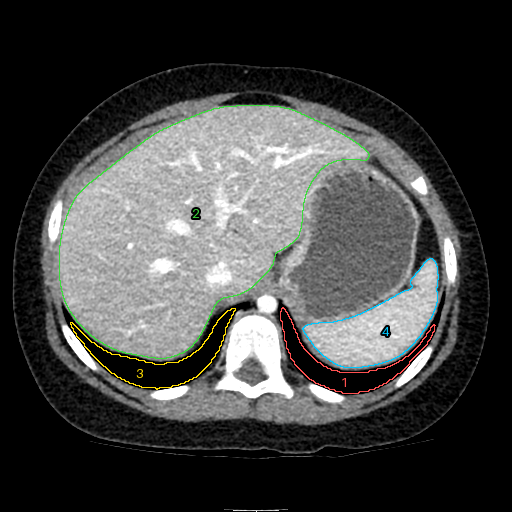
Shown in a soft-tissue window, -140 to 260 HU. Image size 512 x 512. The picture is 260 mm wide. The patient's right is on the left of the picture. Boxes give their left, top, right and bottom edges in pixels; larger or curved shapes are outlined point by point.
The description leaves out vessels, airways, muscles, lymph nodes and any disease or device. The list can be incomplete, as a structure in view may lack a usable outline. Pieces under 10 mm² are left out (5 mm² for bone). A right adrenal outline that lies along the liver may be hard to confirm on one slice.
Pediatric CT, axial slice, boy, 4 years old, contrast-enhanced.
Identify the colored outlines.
1: left lung
2: liver
3: right lung
4: spleen
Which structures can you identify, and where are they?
- Spinal canal: left=240, top=359, right=264, bottom=382
- Right lung: outline (231, 308) (235, 310) (225, 328) (219, 350) (211, 362) (196, 377) (178, 385) (157, 389) (129, 383) (111, 373) (84, 346) (70, 324) (72, 322) (92, 342) (112, 354) (163, 364) (177, 362) (197, 350) (212, 331) (217, 320)
- Left lung: outline (282, 307) (291, 319) (303, 347) (318, 362) (340, 372) (367, 372) (389, 366) (407, 356) (420, 343) (430, 327) (435, 325) (427, 344) (392, 379) (368, 391) (342, 393) (315, 383) (294, 364) (284, 340) (280, 320)
- Liver: outline (236, 105) (269, 105) (295, 110) (349, 137) (369, 156) (366, 160) (337, 160) (319, 171) (305, 195) (298, 237) (275, 254) (269, 270) (251, 288) (216, 303) (201, 334) (187, 350) (171, 357) (155, 358) (125, 353) (103, 344) (76, 321) (64, 301) (60, 286) (60, 238) (74, 198) (89, 182) (159, 130) (213, 108)
- Spleen: outline (429, 258) (437, 266) (436, 306) (420, 336) (399, 356) (374, 365) (343, 367) (323, 356) (304, 333) (302, 328) (307, 324) (354, 316) (409, 289) (411, 278)
- Stomach: outline (345, 160) (361, 161) (374, 167) (392, 180) (414, 205) (419, 226) (413, 267) (401, 287) (370, 307) (336, 319) (309, 320) (302, 317) (294, 297) (284, 285) (282, 267) (285, 258) (302, 240) (304, 208) (312, 184) (324, 169)
- Bones: left=48, top=202, right=62, bottom=241; outline (63, 326) (66, 326) (79, 341) (95, 364) (95, 369) (88, 366) (73, 350) (64, 335) (62, 328); left=151, top=386, right=187, bottom=400; outline (253, 315) (269, 320) (277, 330) (280, 351) (279, 367) (284, 381) (293, 393) (290, 397) (277, 392) (264, 392) (256, 397) (247, 397) (239, 391) (216, 388) (227, 373) (226, 350) (234, 324) (246, 316) with a hole (253, 352) (264, 365) (269, 377) (251, 386) (236, 379) (232, 372) (240, 366) (244, 358); left=309, top=384, right=343, bottom=402; outline (429, 347) (431, 348) (429, 357) (418, 372) (401, 385) (396, 385) (397, 381) (412, 362) (424, 350); left=411, top=177, right=426, bottom=194; left=443, top=238, right=456, bottom=281
- Skin surface: outline (200, 63) (298, 67) (345, 78) (377, 92) (402, 108) (421, 125) (441, 152) (461, 188) (479, 232) (487, 267) (489, 310) (483, 346) (467, 385) (449, 410) (427, 429) (387, 445) (367, 449) (330, 449) (302, 456) (270, 451) (164, 449) (116, 443) (88, 435) (66, 421) (41, 392) (20, 345) (12, 301) (16, 236) (32, 187) (60, 143) (102, 101) (144, 77)